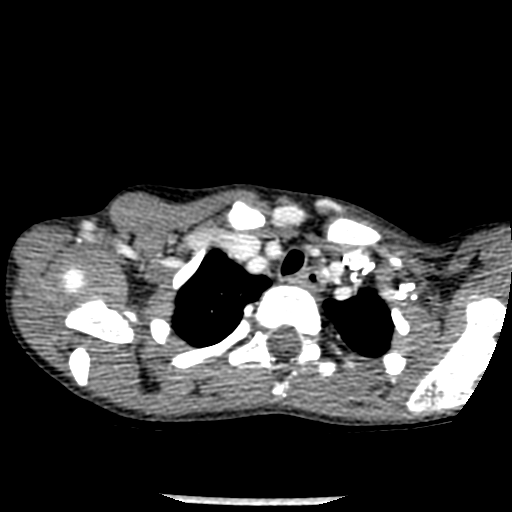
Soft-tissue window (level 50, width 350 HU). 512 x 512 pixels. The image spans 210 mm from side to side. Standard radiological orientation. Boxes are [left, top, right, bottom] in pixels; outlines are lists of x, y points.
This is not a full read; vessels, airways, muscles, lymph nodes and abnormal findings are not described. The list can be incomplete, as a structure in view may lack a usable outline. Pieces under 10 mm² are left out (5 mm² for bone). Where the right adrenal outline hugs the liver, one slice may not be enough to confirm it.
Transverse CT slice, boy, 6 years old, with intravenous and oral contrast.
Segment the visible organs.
- Right lung: outline 215,249 247,272 266,277 269,285 256,300 244,307 239,322 229,334 216,343 196,346 180,337 173,327 175,301 179,290 196,272 204,258
- Spinal canal: [268, 326, 300, 359]
- Esophagus: [297, 267, 325, 291]
- Left lung: outline 363,291 371,292 382,302 391,321 387,347 377,355 365,354 352,347 344,339 329,313 331,306 335,303 354,298
- Bones: [65, 300, 133, 343]; [69, 347, 90, 385]; [124, 312, 135, 321]; [150, 319, 169, 343]; outline 243,320 245,320 249,325 249,330 245,336 234,342 220,354 206,357 199,363 191,365 186,368 180,368 172,363 173,359 179,354 218,344 230,335; [173, 248, 204, 288]; [228, 201, 264, 229]; outline 257,332 260,332 265,340 265,345 269,354 269,363 264,363 260,358 256,358 252,361 245,361 237,365 232,364 229,361 230,353 249,343; [245, 306, 252, 315]; [256, 286, 320, 334]; [273, 382, 287, 395]; [298, 346, 319, 363]; [319, 362, 334, 375]; [328, 219, 379, 245]; [383, 352, 405, 374]; [391, 308, 409, 335]; outline 485,298 497,300 504,307 504,313 495,347 475,387 458,405 411,410 407,405 411,395 465,331 468,304
- Skin surface: outline 229,183 260,184 332,196 365,208 425,238 441,237 485,223 510,226 511,282 507,300 510,308 491,356 463,404 444,420 419,427 335,426 284,416 200,423 145,422 114,415 82,399 51,377 26,353 2,307 0,276 13,245 27,229 48,219 95,210 120,192 137,185 209,186